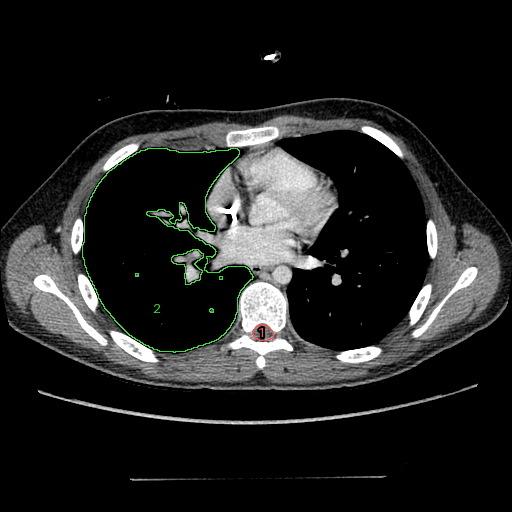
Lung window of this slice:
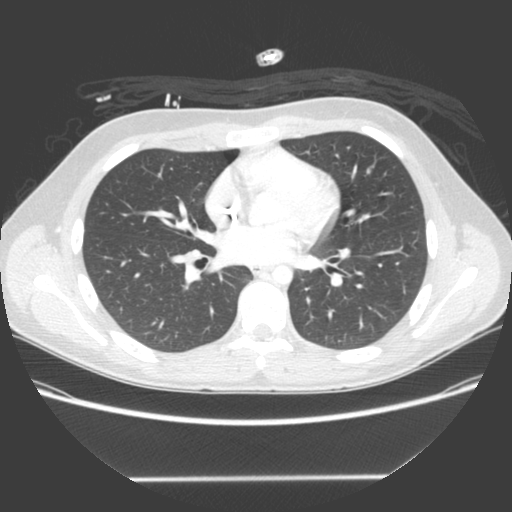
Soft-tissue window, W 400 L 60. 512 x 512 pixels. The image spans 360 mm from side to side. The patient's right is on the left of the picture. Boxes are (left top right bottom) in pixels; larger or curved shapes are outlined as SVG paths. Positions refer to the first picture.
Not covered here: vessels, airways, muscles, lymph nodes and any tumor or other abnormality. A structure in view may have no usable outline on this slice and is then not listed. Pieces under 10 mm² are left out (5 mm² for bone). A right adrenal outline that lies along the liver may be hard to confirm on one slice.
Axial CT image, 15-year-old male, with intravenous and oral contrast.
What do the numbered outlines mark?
1: spinal canal
2: right lung
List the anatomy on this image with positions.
- Right lung: outline M147 148L179 152L239 150L238 156L219 174L205 197V211L215 225L214 231L193 228L181 202V219L174 224L169 221L173 216L163 209L146 213L158 217L168 226L188 230L212 246L216 251L212 257H206L204 269L208 272H218L227 266H245L253 276L239 293L237 312L226 332L214 341L185 351H159L129 335L104 308L82 257L84 215L96 186L117 164Z with a hole M193 249L203 254L194 263L202 271L198 280L186 284L185 266L174 263L171 258Z
- Heart: outline M268 144L281 148L325 174L335 188L337 204L315 240L301 255L283 263H250L234 258L225 249L206 201L229 165L250 149Z
- Esophagus: (251 266 273 273)
- Spinal canal: (252 324 273 340)
- Left lung: outline M345 130L364 134L382 144L409 173L423 205L427 265L409 308L382 337L362 347L333 349L305 339L296 330L290 316L287 291L296 270L312 271L327 265L336 266L326 258L313 255L310 249L336 218L340 193L326 172L299 159L280 142L287 138Z with a hole M344 247L350 254L341 259L338 254Z with a hole M334 272L342 276L339 286L330 283L329 275Z
- Bones: outline M42 274L48 275L52 279L56 287L76 307L84 320L102 336L106 341L104 345L92 337L80 325L71 308L61 298L51 292H45L35 286L33 282L34 279Z; (71 220 83 252); outline M80 275L84 276L89 281L95 293L97 302L92 310L84 301L79 289L78 277Z; outline M130 144L136 145L137 148L108 169H104L105 163L114 153Z; outline M112 332L121 333L141 344L151 352L156 361H144L131 355L114 341L111 334Z; (226 127 278 146); outline M244 335L255 342H272L277 339H283L292 348L291 350L277 349L265 353L263 355L265 364L260 368L256 363V360L261 355L259 353L248 347H240L235 349L230 345Z; (240 282 286 331); (338 347 379 362); outline M366 126L374 128L390 138L399 148L401 155L397 154L380 141L364 132L362 128Z; outline M427 285L430 286L431 289L428 302L419 318L414 323H411L410 310L420 291Z; outline M469 267H474L477 270L476 276L473 280L465 287L460 288L452 293L443 303L436 316L427 328L420 335L414 336V331L420 328L427 321L432 312L456 284V282L463 272Z; (427 221 437 257)
- Skin surface: outline M319 98L366 100L390 108L408 119L510 234V295L493 322L460 345L435 355L398 377L364 387L307 393H226L208 388L179 391L137 385L74 363L25 337L13 327L1 295V227L93 131L117 118L148 110H255Z